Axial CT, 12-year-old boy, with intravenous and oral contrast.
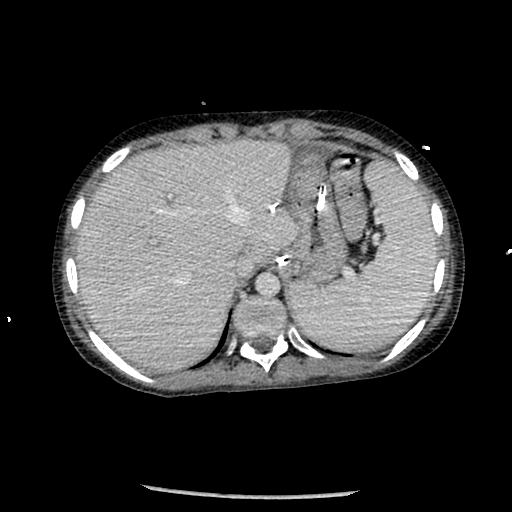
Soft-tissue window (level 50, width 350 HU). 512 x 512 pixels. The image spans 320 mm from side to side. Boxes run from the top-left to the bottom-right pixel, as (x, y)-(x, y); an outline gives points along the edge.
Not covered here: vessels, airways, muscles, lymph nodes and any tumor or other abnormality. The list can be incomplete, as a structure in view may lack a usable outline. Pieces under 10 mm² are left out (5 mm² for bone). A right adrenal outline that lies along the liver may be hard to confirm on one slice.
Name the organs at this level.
Vertebral canal, esophagus, liver, spleen, stomach and large bowel.
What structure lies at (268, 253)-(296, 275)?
Esophagus.
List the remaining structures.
- Vertebral canal: (251, 334)-(276, 350)
- Liver: outline (241, 139) (278, 142) (289, 147) (290, 165) (280, 202) (296, 223) (298, 232) (291, 241) (274, 251) (257, 271) (238, 281) (219, 341) (206, 358) (171, 372) (145, 371) (121, 355) (100, 334) (84, 304) (77, 270) (77, 245) (90, 197) (109, 173) (138, 154); area 143.7 cm²
- Spleen: outline (374, 158) (386, 161) (403, 173) (423, 198) (434, 235) (434, 274) (423, 308) (398, 337) (371, 351) (342, 352) (318, 345) (300, 331) (292, 311) (288, 282) (339, 282) (357, 275) (375, 259) (378, 245) (386, 233) (372, 202) (371, 190) (364, 182) (364, 169); area 56.8 cm²
- Stomach: outline (309, 152) (320, 157) (327, 172) (333, 206) (347, 248) (345, 262) (336, 276) (322, 282) (290, 279) (296, 272) (298, 257) (288, 248) (298, 237) (300, 225) (289, 205) (289, 187) (295, 165); area 21.1 cm²
- Large bowel: (330, 152)-(367, 241); area 9.4 cm²
- Bone: (66, 259)-(77, 292); (71, 199)-(84, 227); outline (90, 332) (93, 332) (130, 367) (151, 381) (139, 379) (120, 369) (97, 348) (90, 337); outline (124, 148) (127, 148) (128, 151) (123, 159) (110, 170) (104, 171) (103, 167) (106, 161) (113, 154); (227, 340)-(235, 354); outline (280, 335) (286, 342) (287, 348) (271, 363) (267, 371) (259, 362) (242, 355) (240, 352) (241, 347) (245, 343) (247, 343) (256, 354) (268, 354) (273, 350) (273, 347) (277, 343) (277, 339); outline (291, 328) (293, 328) (297, 332) (299, 337) (307, 345) (315, 350) (322, 357) (315, 357) (309, 355) (297, 348) (292, 343) (288, 335) (288, 331); outline (422, 320) (424, 320) (422, 328) (410, 343) (394, 356) (389, 359) (386, 359) (395, 345); outline (396, 154) (404, 156) (412, 163) (417, 171) (416, 179) (411, 178) (403, 170); (431, 204)-(442, 234); (433, 260)-(444, 291)
- Body surface (skin): outline (317, 108) (362, 114) (390, 128) (424, 155) (447, 189) (461, 229) (465, 270) (457, 315) (443, 341) (413, 365) (380, 377) (286, 389) (179, 397) (132, 389) (91, 365) (70, 341) (59, 317) (52, 287) (52, 258) (60, 211) (72, 185) (89, 162) (124, 130) (153, 118) (199, 111)